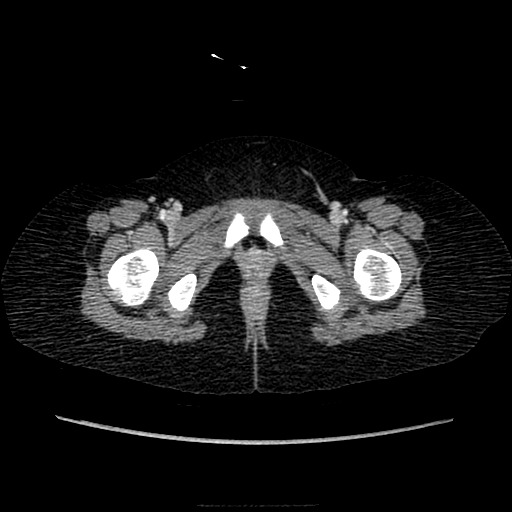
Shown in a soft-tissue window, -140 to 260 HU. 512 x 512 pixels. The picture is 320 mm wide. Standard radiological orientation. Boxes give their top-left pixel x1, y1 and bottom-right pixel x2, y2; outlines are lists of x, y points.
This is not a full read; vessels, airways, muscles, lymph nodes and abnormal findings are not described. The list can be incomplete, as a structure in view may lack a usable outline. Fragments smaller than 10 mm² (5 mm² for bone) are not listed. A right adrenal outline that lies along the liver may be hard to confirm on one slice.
Transverse CT slice, 7-year-old female, IV contrast given.
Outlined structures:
- Upper right femur: outline [140, 250, 149, 250, 153, 253, 158, 271, 145, 300, 138, 305, 132, 306, 123, 303, 115, 295, 108, 281, 108, 274, 113, 264, 119, 258]
- Rectum: outline [253, 278, 259, 280, 261, 285, 261, 292, 259, 298, 256, 301, 250, 297, 248, 290, 249, 281]
- Upper left femur: outline [364, 250, 373, 250, 388, 255, 395, 261, 399, 269, 399, 286, 392, 295, 385, 299, 371, 300, 365, 297, 360, 291, 359, 284, 354, 277, 354, 266, 357, 255]
- Remaining bones: outline [190, 273, 196, 277, 195, 289, 187, 307, 183, 310, 179, 310, 173, 307, 170, 303, 168, 298, 168, 292, 176, 282]; outline [236, 214, 242, 215, 244, 223, 248, 226, 248, 232, 231, 246, 227, 246, 225, 243, 226, 234]; outline [268, 215, 271, 217, 272, 221, 279, 230, 282, 239, 282, 242, 279, 245, 272, 243, 260, 233, 261, 224]; outline [315, 275, 324, 278, 339, 290, 339, 298, 337, 301, 338, 302, 329, 309, 323, 308, 315, 294, 311, 282, 312, 278]
- Body surface (skin): outline [247, 135, 277, 136, 313, 146, 370, 180, 413, 174, 433, 178, 459, 192, 485, 215, 510, 247, 510, 297, 501, 316, 467, 352, 446, 363, 388, 379, 292, 394, 205, 395, 157, 387, 55, 361, 31, 350, 16, 338, 1, 297, 1, 267, 24, 228, 50, 200, 84, 182, 125, 184, 152, 174, 204, 144]